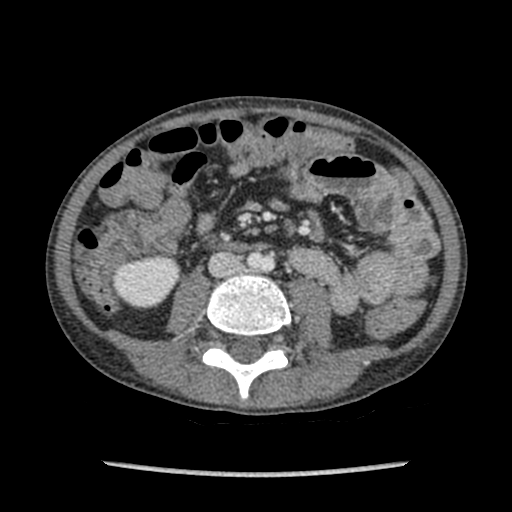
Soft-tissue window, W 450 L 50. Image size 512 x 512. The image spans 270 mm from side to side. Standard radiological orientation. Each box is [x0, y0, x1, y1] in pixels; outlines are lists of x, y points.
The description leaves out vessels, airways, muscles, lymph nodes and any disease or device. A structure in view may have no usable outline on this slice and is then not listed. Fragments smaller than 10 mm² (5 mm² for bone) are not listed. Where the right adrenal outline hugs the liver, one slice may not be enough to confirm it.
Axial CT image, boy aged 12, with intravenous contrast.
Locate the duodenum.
Outline 209,236 212,236 225,242 242,242 249,247 249,250 246,252 234,252 226,249 208,250 202,245 202,243 204,239.
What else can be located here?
- Large bowel: outline 271,116 283,116 335,130 351,137 354,149 350,152 318,153 303,161 286,158 257,165 232,156 223,144 216,144 199,145 165,159 159,164 163,198 181,198 189,206 180,244 171,251 139,253 115,265 109,285 119,305 111,313 97,308 80,287 74,274 74,262 78,235 94,224 104,210 98,183 105,171 130,149 142,147 152,135 171,127 222,117 252,122; outline 406,295 417,296 423,301 425,306 419,318 403,330 390,337 384,339 373,339 369,337 364,332 363,327 366,317 370,313 381,309 401,296; outline 392,165 403,169 410,175 417,187 417,192 415,194 406,190 393,176 390,170 390,167
- Right kidney: outline 158,255 170,256 176,260 179,266 177,282 166,297 152,307 137,308 128,304 118,296 112,286 114,272 122,264
- Small bowel: outline 192,151 201,151 205,153 209,157 208,164 196,175 187,195 181,196 169,194 167,192 166,184 170,167 178,158; outline 203,212 211,213 214,216 216,222 203,237 200,237 197,235 195,231 194,224 196,216; [227, 160, 251, 178]; [252, 242, 272, 248]; outline 323,154 352,154 372,160 386,170 403,190 416,197 428,212 441,247 435,256 427,260 428,278 421,292 399,293 378,305 372,305 362,297 353,312 341,315 332,309 328,287 291,265 289,250 314,248 326,253 337,270 346,275 369,252 393,251 386,238 356,221 354,204 347,195 332,191 319,203 291,197 291,186 278,175 280,169 291,160 303,163
- Bone: outline 211,348 218,348 225,352 234,361 245,365 256,362 269,351 281,350 287,359 287,363 281,368 269,369 258,374 251,381 248,387 247,396 243,398 240,394 238,383 230,372 221,367 211,366 203,361 203,355; outline 240,276 260,277 271,282 285,299 290,314 289,323 282,324 274,331 254,334 225,331 215,326 207,314 212,294 229,279
- Body surface (skin): outline 228,96 306,99 351,111 404,143 446,189 465,236 465,288 446,337 429,360 410,376 363,399 332,409 246,416 188,407 123,385 92,366 62,331 48,296 46,249 58,208 73,182 106,148 149,120 185,104